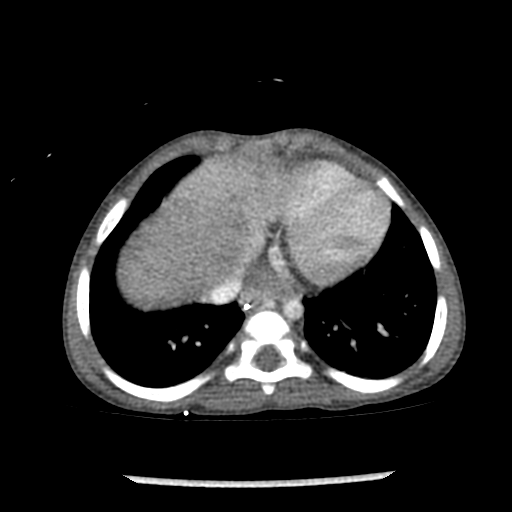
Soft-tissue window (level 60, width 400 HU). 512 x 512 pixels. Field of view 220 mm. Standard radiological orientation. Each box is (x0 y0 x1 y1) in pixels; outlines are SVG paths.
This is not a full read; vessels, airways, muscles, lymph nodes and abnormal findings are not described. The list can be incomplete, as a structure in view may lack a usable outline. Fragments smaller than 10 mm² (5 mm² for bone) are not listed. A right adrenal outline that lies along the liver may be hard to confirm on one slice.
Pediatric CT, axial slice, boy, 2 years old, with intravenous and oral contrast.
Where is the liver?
Outline M230 154H258L273 160L281 168L280 174L268 185L243 221L245 271L239 278L226 279L197 299L181 305L152 311L132 305L122 294L117 281L118 256L123 245L193 169L213 156Z.
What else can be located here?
- Right lung: outline M190 156L197 157L198 163L173 185L119 248L114 267L115 286L125 302H131L142 312L165 311L195 303L221 306L235 302L244 317L235 334L202 371L173 385L148 387L120 375L98 350L90 326V276L100 247L147 179L168 162Z
- Esophagus: (239 294 258 310)
- Heart: outline M310 161L330 162L357 174L382 194L389 212L387 229L374 254L340 280L315 288L278 277L255 262L245 250V222L265 192L287 170Z
- Spinal canal: (255 347 280 369)
- Left lung: outline M393 205L403 212L417 231L433 270L436 293L433 323L421 354L404 369L387 377L354 375L332 366L311 347L304 335L303 300L319 295L366 267L386 237Z
- Bones: (76 269 88 334); (97 200 125 242); outline M106 370L131 384L150 389H165L178 386L195 379L205 377L208 378L192 391L177 399L161 401L139 397L122 389L110 379L106 373Z; outline M262 311L274 312L282 318L288 330L281 338L289 339L293 343V354L296 359L310 369L307 377L288 376L275 381L270 393L264 391V382L250 377H238L230 380L225 374L228 367L239 364L242 355V343L254 339L246 331V326L254 315Z with a hole M265 343H273L279 349L286 359L284 366L272 372H263L250 363L256 350Z; outline M331 371L341 372L349 376L366 380L395 379L397 380V382L394 385L380 391L361 392L352 389L338 381L330 374Z; (378 178 402 205); (420 227 439 267); outline M440 298L444 299L446 305L445 327L442 337L433 355L424 362L428 343L433 330L438 300Z
- Skin surface: outline M290 128L324 132L364 150L407 187L429 217L449 253L463 298L465 333L451 368L436 383L406 397L341 411L289 410L251 415L184 411L173 415H152L118 407L95 395L78 378L68 359L62 312L72 261L102 201L133 168L166 144L187 134L217 130L250 135Z